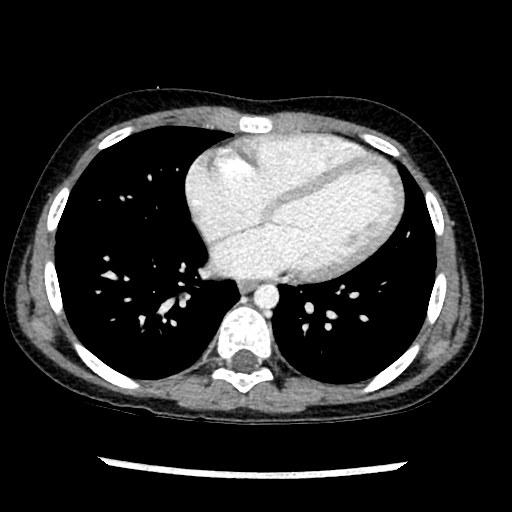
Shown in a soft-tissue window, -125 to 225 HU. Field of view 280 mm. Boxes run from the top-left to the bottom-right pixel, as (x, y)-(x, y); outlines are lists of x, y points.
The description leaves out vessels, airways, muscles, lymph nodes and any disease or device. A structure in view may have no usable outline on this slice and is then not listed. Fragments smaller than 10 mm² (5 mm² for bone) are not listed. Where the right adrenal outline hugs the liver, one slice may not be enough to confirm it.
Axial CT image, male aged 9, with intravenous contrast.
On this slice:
[{"structure": "right lung", "location": ["outline (165, 126) (201, 128) (227, 135) (195, 156) (183, 178) (183, 195) (189, 221) (205, 249) (205, 258) (195, 268) (193, 279) (217, 284) (230, 280) (239, 295) (223, 314) (203, 350) (186, 367) (163, 377) (148, 379) (133, 377) (111, 367) (93, 353) (72, 328) (56, 270) (56, 235) (70, 193) (90, 163) (103, 150) (125, 138) with a hole (119, 193) (130, 193) (134, 198) (121, 202) (117, 197) with a hole (182, 260) (188, 265) (185, 274) (177, 270) with a hole (108, 267) (119, 275) (128, 275) (131, 280) (125, 283) (101, 278) (99, 274) with a hole (179, 279) (197, 283) (202, 289) (190, 288) (192, 298) (188, 306) (183, 310) (175, 305) (167, 314) (178, 321) (176, 328) (168, 323) (156, 324) (153, 313) (160, 302) (181, 290) (176, 283) with a hole (139, 313) (148, 316) (145, 324) (149, 327) (142, 334) (137, 325)"]},
{"structure": "heart", "location": ["outline (302, 132) (339, 136) (392, 163) (401, 180) (404, 200) (397, 224) (362, 261) (327, 279) (286, 282) (215, 276) (208, 267) (210, 251) (186, 200) (185, 181) (192, 163) (209, 147) (236, 136)"]},
{"structure": "spinal canal", "location": ["(231, 349)-(257, 372)"]},
{"structure": "esophagus", "location": ["(237, 279)-(259, 294)"]},
{"structure": "left lung", "location": ["outline (401, 167) (421, 191) (433, 229) (435, 266) (423, 320) (403, 352) (376, 373) (364, 379) (340, 383) (311, 377) (286, 358) (276, 340) (272, 319) (280, 303) (279, 287) (292, 286) (302, 294) (303, 286) (335, 280) (378, 251) (404, 217) (406, 190) with a hole (341, 283) (346, 285) (346, 289) (337, 296) (332, 292) with a hole (354, 289) (362, 293) (351, 300) (345, 292) with a hole (306, 299) (316, 306) (311, 316) (303, 310) with a hole (327, 307) (340, 316) (332, 321) (334, 326) (328, 332) (323, 328) (323, 322) (327, 320) (323, 311) with a hole (355, 313) (364, 313) (370, 320) (363, 324) with a hole (304, 321) (310, 322) (305, 339) (300, 328)"]},
{"structure": "bones", "location": ["(44, 262)-(61, 312)", "outline (64, 188) (66, 188) (68, 192) (67, 199) (56, 226) (53, 229) (49, 229) (47, 226) (47, 217) (49, 210) (56, 196)", "outline (76, 345) (79, 345) (87, 350) (105, 365) (128, 378) (137, 386) (133, 388) (121, 387) (109, 382) (100, 376) (82, 359) (76, 349)", "(99, 128)-(130, 148)", "outline (220, 368) (230, 370) (234, 373) (243, 373) (248, 375) (266, 369) (270, 372) (272, 377) (271, 379) (259, 381) (247, 391) (241, 392) (229, 381) (213, 377) (214, 372)", "(218, 307)-(269, 358)", "(240, 117)-(271, 132)", "(364, 135)-(398, 155)", "outline (414, 346) (417, 346) (418, 349) (413, 359) (398, 375) (377, 389) (365, 391) (365, 389) (382, 371)", "outline (428, 192) (434, 196) (442, 213) (443, 230) (440, 234) (436, 231) (428, 210) (426, 202) (426, 194)", "(428, 274)-(446, 322)"]},
{"structure": "skin surface", "location": ["outline (151, 88) (205, 90) (260, 100) (349, 96) (379, 102) (417, 123) (439, 147) (455, 176) (469, 214) (481, 264) (481, 329) (473, 351) (454, 376) (423, 401) (389, 415) (325, 423) (238, 424) (174, 419) (109, 405) (76, 394) (42, 372) (18, 345) (1, 297) (1, 280) (20, 220) (42, 171) (74, 125) (111, 98)"]}]